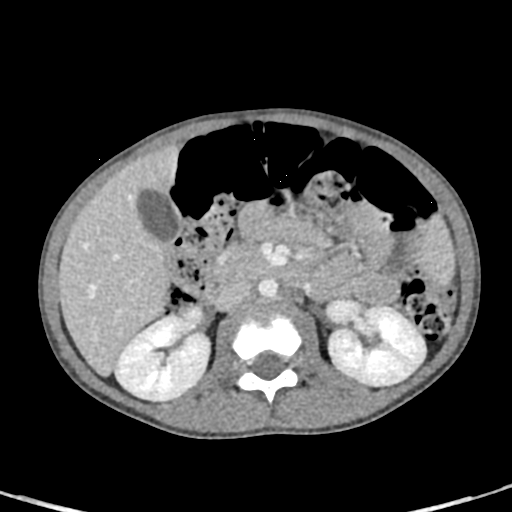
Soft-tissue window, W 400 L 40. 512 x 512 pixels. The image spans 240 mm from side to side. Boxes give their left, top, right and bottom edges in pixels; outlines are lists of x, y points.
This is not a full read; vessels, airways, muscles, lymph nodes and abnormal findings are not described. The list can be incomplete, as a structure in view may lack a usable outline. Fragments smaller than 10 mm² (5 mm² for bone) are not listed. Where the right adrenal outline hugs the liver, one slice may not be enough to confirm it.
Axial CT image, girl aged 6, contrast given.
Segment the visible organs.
[{"structure": "liver", "location": ["outline (168, 144) (177, 145) (169, 184) (165, 188) (144, 184) (136, 190) (131, 201) (138, 226) (162, 252) (159, 309) (120, 346) (109, 375) (103, 376) (84, 359) (63, 318) (59, 295) (62, 248) (77, 215) (105, 183) (133, 162)"]},
{"structure": "right kidney", "location": ["outline (197, 307) (203, 316) (189, 333) (201, 332) (211, 343) (207, 365) (199, 380) (183, 394) (168, 401) (141, 399) (124, 389) (114, 376) (114, 367) (128, 341) (165, 316) (183, 315) with a hole (185, 334) (188, 335) (166, 357) (162, 366) (164, 353) (151, 350) (171, 345)"]},
{"structure": "gallbladder", "location": ["outline (146, 186) (154, 186) (161, 189) (180, 214) (180, 231) (177, 236) (167, 244) (159, 243) (153, 239) (143, 229) (136, 217) (134, 211) (134, 197) (140, 189)"]},
{"structure": "large intestine", "location": ["outline (256, 118) (315, 126) (374, 144) (394, 155) (423, 181) (436, 198) (439, 210) (432, 215) (423, 233) (418, 252) (419, 265) (434, 284) (441, 287) (455, 284) (457, 287) (455, 315) (440, 341) (428, 342) (414, 322) (395, 305) (401, 295) (400, 277) (414, 256) (419, 228) (415, 220) (391, 219) (386, 226) (370, 204) (354, 203) (345, 212) (351, 237) (346, 241) (323, 229) (283, 190) (265, 199) (250, 201) (240, 208) (236, 217) (237, 238) (215, 260) (200, 303) (183, 313) (160, 315) (164, 248) (173, 243) (183, 229) (183, 217) (178, 209) (182, 200) (177, 185) (172, 182) (180, 145) (190, 136)"]},
{"structure": "small intestine", "location": ["left=169, top=185, right=179, bottom=203", "outline (280, 191) (324, 232) (343, 242) (352, 240) (347, 210) (355, 204) (372, 207) (385, 227) (392, 220) (414, 221) (417, 231) (413, 253) (398, 277) (398, 298) (391, 304) (368, 304) (350, 298) (316, 303) (308, 295) (311, 272) (303, 257) (279, 242) (243, 240) (238, 227) (240, 210) (248, 203) (267, 200)"]},
{"structure": "duodenum", "location": ["outline (292, 261) (301, 262) (308, 267) (309, 277) (306, 281) (293, 281) (277, 278) (238, 278) (228, 282) (214, 298) (209, 299) (206, 296) (214, 269) (219, 264) (225, 263) (232, 272) (241, 274) (260, 272) (271, 266) (284, 266)"]},
{"structure": "pancreas", "location": ["outline (250, 242) (253, 242) (258, 246) (261, 253) (267, 260) (268, 265) (262, 269) (257, 270) (233, 270) (230, 266) (230, 260) (234, 252) (240, 245)"]},
{"structure": "spinal canal", "location": ["outline (265, 350) (277, 352) (283, 361) (283, 366) (280, 373) (277, 376) (270, 379) (259, 377) (254, 372) (253, 369) (254, 358) (257, 354)"]},
{"structure": "left kidney", "location": ["outline (339, 299) (357, 302) (366, 308) (388, 306) (402, 314) (426, 344) (427, 354) (420, 366) (404, 380) (387, 387) (370, 387) (338, 370) (328, 352) (328, 337) (333, 330) (346, 328) (353, 331) (365, 348) (377, 346) (382, 341) (377, 333) (362, 332) (351, 321) (343, 324) (330, 321) (324, 313) (325, 307) (328, 302)"]},
{"structure": "spleen", "location": ["outline (436, 214) (440, 215) (447, 225) (455, 256) (455, 274) (452, 280) (445, 285) (440, 285) (433, 281) (424, 271) (420, 262) (422, 244) (429, 225)"]},
{"structure": "bones", "location": ["outline (277, 317) (287, 319) (297, 332) (300, 343) (296, 350) (291, 355) (286, 356) (271, 349) (264, 349) (252, 358) (241, 358) (233, 347) (241, 327) (252, 321) (261, 328) (267, 328) (271, 325) (272, 320)", "outline (287, 369) (290, 369) (296, 375) (297, 380) (295, 384) (292, 386) (282, 386) (278, 388) (274, 392) (271, 401) (267, 398) (262, 390) (246, 390) (242, 388) (238, 383) (240, 378) (245, 373) (250, 372) (262, 380) (270, 381) (276, 378)"]},
{"structure": "skin surface", "location": ["outline (270, 110) (314, 111) (367, 126) (415, 152) (449, 183) (469, 215) (477, 240) (480, 295) (475, 323) (464, 348) (438, 379) (404, 404) (363, 425) (322, 434) (230, 439) (203, 439) (170, 433) (125, 415) (92, 397) (71, 379) (59, 363) (44, 330) (38, 299) (38, 272) (44, 241) (55, 216) (73, 191) (99, 166) (142, 138) (167, 126) (201, 116)"]}]